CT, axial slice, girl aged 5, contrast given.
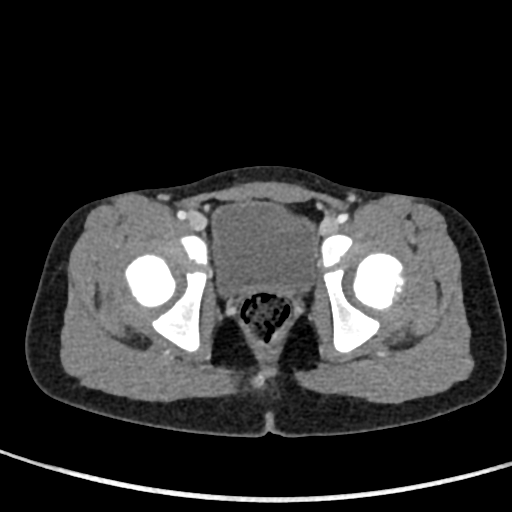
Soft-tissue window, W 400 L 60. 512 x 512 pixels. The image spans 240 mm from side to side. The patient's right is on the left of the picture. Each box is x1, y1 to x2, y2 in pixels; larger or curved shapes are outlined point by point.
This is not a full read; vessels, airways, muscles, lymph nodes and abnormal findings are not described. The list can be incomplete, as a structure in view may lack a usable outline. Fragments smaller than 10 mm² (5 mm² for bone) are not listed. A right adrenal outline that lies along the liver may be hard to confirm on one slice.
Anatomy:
Urinary bladder: outline [244, 202, 277, 203, 314, 225, 314, 276, 307, 291, 298, 293, 276, 286, 258, 286, 228, 295, 220, 294, 213, 255, 211, 215, 218, 206]
Rectum: outline [260, 289, 281, 292, 293, 304, 293, 311, 287, 327, 278, 341, 268, 350, 263, 349, 255, 342, 237, 314, 237, 309, 245, 297]
Right femoral head: outline [146, 253, 153, 253, 163, 259, 175, 281, 175, 288, 171, 296, 164, 303, 152, 307, 137, 302, 130, 290, 125, 273, 126, 267, 133, 260]
Left femoral head: outline [371, 253, 384, 253, 394, 256, 400, 261, 405, 271, 405, 287, 401, 297, 396, 303, 385, 308, 375, 308, 366, 305, 354, 294, 353, 280, 357, 267, 360, 261]
Other bones: outline [194, 272, 202, 272, 206, 278, 199, 301, 199, 345, 195, 350, 189, 351, 158, 332, 152, 323, 167, 312, 183, 296, 187, 288, 187, 274]; outline [186, 236, 195, 236, 204, 243, 206, 248, 206, 262, 204, 264, 198, 263, 194, 259, 191, 259, 189, 257, 181, 242, 181, 239]; outline [333, 235, 346, 236, 351, 240, 351, 244, 337, 262, 330, 266, 325, 266, 323, 264, 322, 246, 324, 241]; outline [338, 269, 343, 271, 341, 290, 346, 301, 379, 324, 375, 333, 347, 352, 339, 351, 334, 345, 332, 307, 324, 279, 325, 274]
Skin surface: outline [264, 165, 298, 168, 364, 189, 431, 198, 452, 207, 468, 221, 483, 246, 510, 341, 505, 370, 485, 397, 439, 417, 376, 431, 321, 437, 225, 437, 159, 429, 104, 417, 60, 402, 38, 386, 26, 360, 28, 319, 50, 246, 61, 226, 75, 211, 114, 194, 174, 186, 225, 170]